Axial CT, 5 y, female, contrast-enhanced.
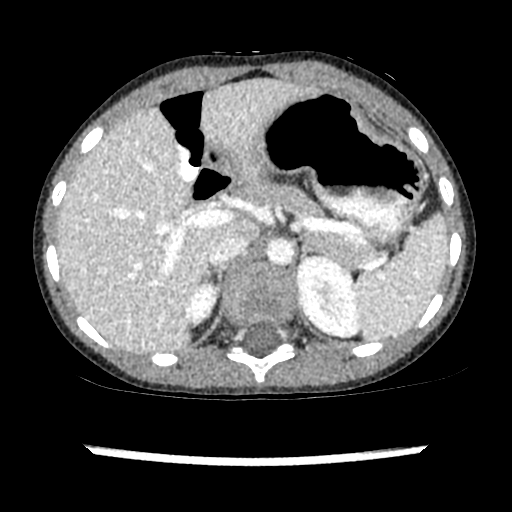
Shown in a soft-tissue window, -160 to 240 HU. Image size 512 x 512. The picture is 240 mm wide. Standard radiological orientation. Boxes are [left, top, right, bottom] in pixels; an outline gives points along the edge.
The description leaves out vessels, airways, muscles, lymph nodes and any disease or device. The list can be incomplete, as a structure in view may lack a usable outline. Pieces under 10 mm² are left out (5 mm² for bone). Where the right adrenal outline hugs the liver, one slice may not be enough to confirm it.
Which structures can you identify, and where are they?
- Spinal canal: [244, 322, 280, 356]
- Liver: outline 149,107 157,109 171,132 179,175 187,194 188,222 195,228 208,229 247,219 255,222 260,232 237,255 219,266 208,267 199,277 182,310 190,334 188,344 174,351 140,354 123,351 110,344 76,305 62,280 58,221 68,186 84,160 120,122; outline 256,77 272,77 320,89 284,102 262,123 257,136 257,149 265,168 275,180 244,182 233,171 224,150 204,137 202,109 208,90; 74.8 cm²
- Spleen: outline 436,211 442,213 445,221 447,262 431,301 405,332 382,340 364,340 356,296 358,275 389,261 402,249 409,232; 15.8 cm²
- Stomach: [204, 146, 228, 169]; outline 322,91 333,91 353,101 376,129 415,152 427,171 428,188 411,225 393,247 376,247 357,221 340,217 327,209 314,193 308,172 278,176 264,161 260,137 267,122 289,102; 34.7 cm²
- Pancreas: outline 252,183 281,183 294,186 320,207 324,214 320,216 301,215 293,213 276,203 257,204 247,201 233,192 233,190 238,186; outline 307,230 329,232 357,240 374,250 375,255 360,266 354,269 349,269 334,258 317,251 302,236 303,232; 7.4 cm²
- Duodenum: [189, 166, 236, 203]; 2.6 cm²
- Large intestine: outline 196,90 203,90 204,92 200,119 205,146 199,168 191,181 185,183 180,170 174,134 160,112 158,104 166,98; 5.9 cm²
- Right adrenal gland: [201, 268, 221, 297]
- Left adrenal gland: [300, 243, 313, 260]
- Right kidney: [185, 283, 216, 328]; 2.2 cm²
- Left kidney: outline 311,256 333,260 351,276 360,323 360,331 357,335 339,338 326,334 320,331 304,312 298,294 297,270 299,265; 8.8 cm²
- Bones: [46, 245, 59, 280]; [52, 181, 66, 205]; [77, 317, 108, 347]; [81, 127, 102, 152]; [152, 353, 177, 366]; outline 284,344 288,344 292,347 293,356 286,360 278,362 270,367 264,374 263,380 259,382 255,378 255,374 249,366 244,363 232,360 227,355 229,353 232,353 232,350 234,348 240,348 244,353 255,358 262,359 267,355 273,353; [353, 342, 381, 357]; [409, 128, 428, 152]; [418, 294, 442, 327]; [439, 177, 453, 205]; [449, 233, 461, 265]
- Skin surface: outline 288,51 330,54 379,76 415,106 441,140 465,188 475,228 471,277 455,317 437,341 406,367 380,381 344,391 195,395 143,389 117,379 86,358 65,338 54,322 38,284 33,255 34,220 41,190 53,163 76,130 103,102 151,68 178,58 206,53